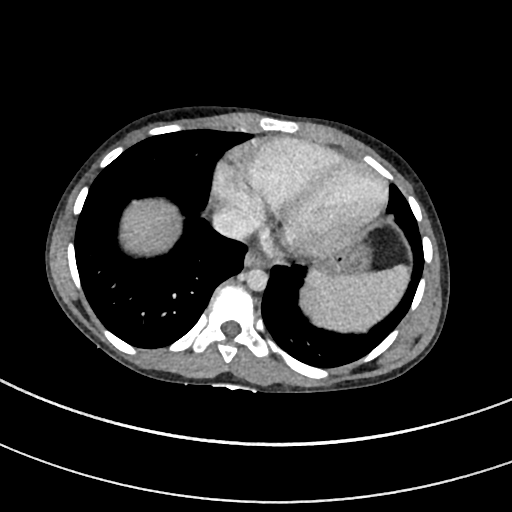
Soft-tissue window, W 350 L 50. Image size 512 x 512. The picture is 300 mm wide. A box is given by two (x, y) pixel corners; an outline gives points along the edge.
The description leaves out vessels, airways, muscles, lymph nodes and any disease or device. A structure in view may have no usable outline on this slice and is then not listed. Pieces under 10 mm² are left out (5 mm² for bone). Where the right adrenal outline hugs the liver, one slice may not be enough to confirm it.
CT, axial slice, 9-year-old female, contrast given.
On this slice:
The vertebral canal is at (222, 320)-(240, 337). Right lung at outline (187, 130) (246, 135) (215, 160) (206, 201) (197, 210) (198, 218) (224, 238) (240, 242) (245, 252) (241, 268) (214, 287) (197, 320) (180, 337) (159, 347) (139, 347) (113, 333) (90, 304) (76, 262) (76, 229) (94, 181) (109, 164) (139, 142) with a hole (152, 193) (169, 195) (181, 205) (187, 216) (184, 235) (167, 256) (147, 263) (131, 262) (115, 249) (115, 222) (130, 197). The left lung is at outline (391, 186) (401, 193) (415, 219) (423, 253) (423, 267) (407, 310) (374, 347) (352, 361) (320, 367) (297, 359) (276, 342) (262, 316) (262, 299) (271, 270) (275, 266) (291, 268) (294, 265) (304, 270) (296, 300) (302, 320) (333, 334) (367, 335) (402, 301) (414, 270) (412, 246) (394, 213) (387, 210). Heart at outline (265, 135) (305, 138) (371, 168) (388, 183) (384, 210) (374, 222) (349, 240) (310, 258) (274, 257) (253, 237) (233, 238) (221, 233) (212, 220) (212, 189) (218, 164) (230, 149). The esophagus is at (245, 249)-(267, 267). Liver: outline (153, 196) (165, 198) (178, 208) (181, 219) (179, 236) (168, 249) (160, 253) (152, 255) (130, 253) (120, 243) (120, 224) (124, 212) (133, 200). Spleen: outline (400, 264) (405, 264) (410, 270) (401, 295) (381, 318) (362, 330) (339, 330) (314, 323) (300, 305) (300, 291) (310, 268) (327, 276) (345, 277) (385, 270). Stomach at (314, 240)-(371, 274). Bone: (67, 244)-(79, 286); (73, 188)-(87, 213); (101, 148)-(121, 166); (105, 331)-(134, 354); (150, 125)-(179, 134); outline (226, 287) (240, 288) (250, 297) (252, 301) (252, 326) (265, 343) (267, 353) (257, 356) (245, 344) (235, 341) (236, 336) (242, 329) (240, 324) (233, 319) (224, 321) (219, 327) (224, 338) (211, 341) (201, 351) (194, 349) (193, 342) (182, 350) (174, 351) (170, 349) (175, 342) (193, 328) (202, 315) (207, 319) (209, 318) (214, 302) (221, 290); (218, 345)-(236, 362); (261, 118)-(297, 131); outline (269, 341) (272, 342) (278, 349) (292, 358) (308, 366) (323, 370) (326, 373) (326, 375) (319, 378) (312, 378) (297, 372) (288, 365) (283, 356) (279, 352) (274, 351) (271, 348) (268, 342); outline (367, 156) (376, 161) (385, 169) (391, 175) (391, 178) (387, 178) (382, 175) (370, 165) (364, 159); outline (394, 331) (396, 331) (397, 334) (393, 341) (381, 353) (372, 359) (366, 361) (365, 359) (368, 355); (408, 197)-(421, 220); (412, 280)-(424, 309); (422, 237)-(432, 262). Body surface (skin) at outline (187, 106) (247, 107) (341, 122) (383, 142) (410, 166) (436, 211) (449, 264) (449, 298) (443, 326) (435, 343) (415, 365) (377, 385) (327, 393) (261, 393) (232, 380) (213, 382) (212, 387) (184, 385) (152, 379) (129, 369) (100, 349) (70, 320) (50, 288) (45, 267) (46, 238) (60, 198) (88, 158) (117, 131) (154, 112).